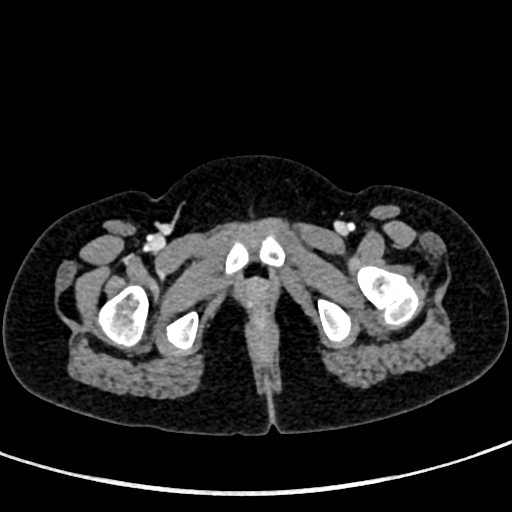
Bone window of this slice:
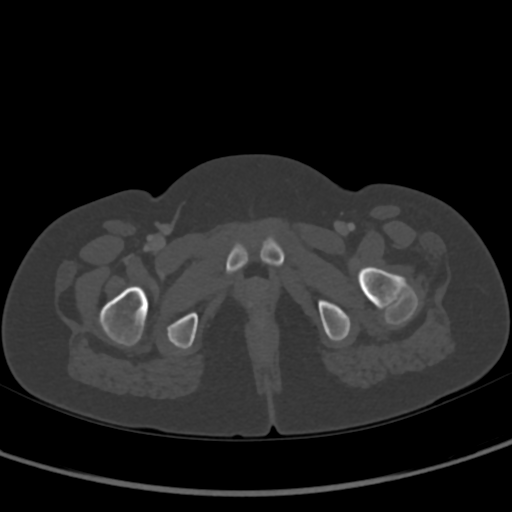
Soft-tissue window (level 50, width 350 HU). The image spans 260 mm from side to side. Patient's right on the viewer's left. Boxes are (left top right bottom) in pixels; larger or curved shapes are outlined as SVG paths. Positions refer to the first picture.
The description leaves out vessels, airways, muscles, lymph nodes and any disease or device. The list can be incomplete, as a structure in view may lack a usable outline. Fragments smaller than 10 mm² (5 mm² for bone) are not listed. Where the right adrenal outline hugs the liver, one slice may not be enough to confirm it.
Axial CT image, 5 y, girl, with contrast.
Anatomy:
- Right proximal femur: outline M133 286L139 287L144 292L148 301V307L139 340L133 345L126 346L115 341L104 331L100 322V312L107 303L127 288Z
- Left proximal femur: outline M364 267H374L404 278L417 298L415 310L407 319L397 324L387 323L384 310L374 304L360 288L357 275Z
- Other bones: outline M191 312H195L197 314V328L192 344L189 347L183 349L174 345L168 339L167 327Z; outline M237 243L241 244L247 252V261L240 268L228 273L226 271V260L229 253Z; outline M269 237H271L278 244L284 254L283 262L280 265H273L267 263L263 261L260 257V251L263 242Z; outline M319 300H325L335 304L348 316L350 321V329L348 334L343 339L338 341L330 339L324 331L318 309Z
- Skin surface: outline M239 155L288 158L345 188L400 186L427 194L452 208L486 247L510 298V341L495 363L466 387L409 413L336 431L273 433L257 437L185 435L113 427L56 409L26 390L1 354V305L20 264L43 231L63 215L85 204L125 191L160 192L206 162Z